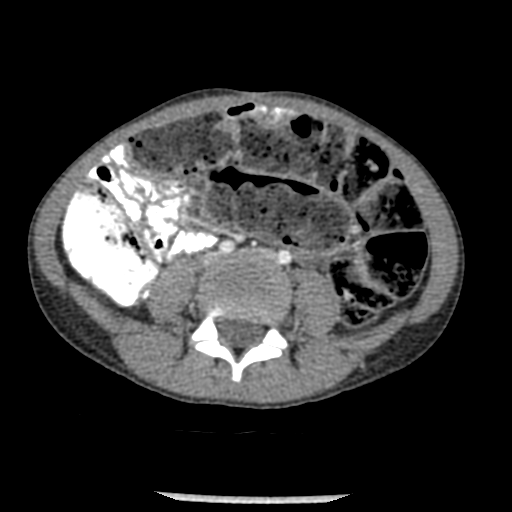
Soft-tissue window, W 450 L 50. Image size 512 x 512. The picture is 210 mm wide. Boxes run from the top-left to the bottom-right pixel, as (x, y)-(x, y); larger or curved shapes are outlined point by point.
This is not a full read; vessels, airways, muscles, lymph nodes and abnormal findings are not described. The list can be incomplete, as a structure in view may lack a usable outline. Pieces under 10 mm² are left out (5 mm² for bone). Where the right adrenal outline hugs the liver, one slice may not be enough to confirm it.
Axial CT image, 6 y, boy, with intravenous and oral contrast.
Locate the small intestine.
Outline (120, 142) (129, 163) (139, 175) (171, 180) (188, 187) (190, 197) (178, 223) (185, 230) (217, 236) (219, 242) (215, 246) (167, 262) (158, 258) (119, 197) (89, 173) (90, 168); (224, 101)-(293, 117).
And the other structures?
Large intestine: outline (85, 178) (94, 180) (118, 200) (159, 264) (158, 273) (147, 293) (129, 307) (118, 305) (81, 278) (64, 251) (61, 241) (64, 217) (73, 195); outline (220, 105) (222, 114) (231, 120) (255, 116) (280, 118) (296, 112) (313, 114) (359, 130) (378, 142) (404, 172) (430, 234) (429, 260) (414, 292) (387, 308) (375, 322) (358, 329) (346, 329) (338, 318) (327, 267) (322, 261) (243, 233) (184, 227) (181, 221) (187, 205) (194, 198) (192, 187) (180, 180) (141, 173) (130, 159) (124, 141) (142, 129)
Bones: outline (216, 308) (219, 308) (221, 311) (220, 314) (212, 318) (217, 332) (217, 340) (220, 345) (229, 351) (236, 363) (239, 363) (245, 354) (253, 347) (259, 345) (266, 334) (272, 329) (276, 330) (285, 340) (286, 346) (277, 357) (255, 361) (245, 366) (241, 371) (239, 380) (235, 381) (232, 379) (232, 366) (227, 360) (218, 356) (208, 355) (196, 349) (195, 345) (197, 343) (192, 339) (194, 332) (210, 312)
Skin surface: outline (211, 88) (241, 92) (292, 91) (336, 104) (406, 150) (435, 180) (459, 226) (464, 249) (464, 273) (457, 302) (446, 326) (434, 343) (413, 362) (361, 387) (294, 407) (247, 409) (195, 404) (166, 397) (107, 369) (68, 343) (48, 321) (34, 294) (27, 257) (30, 224) (43, 196) (70, 164) (109, 132) (176, 96)